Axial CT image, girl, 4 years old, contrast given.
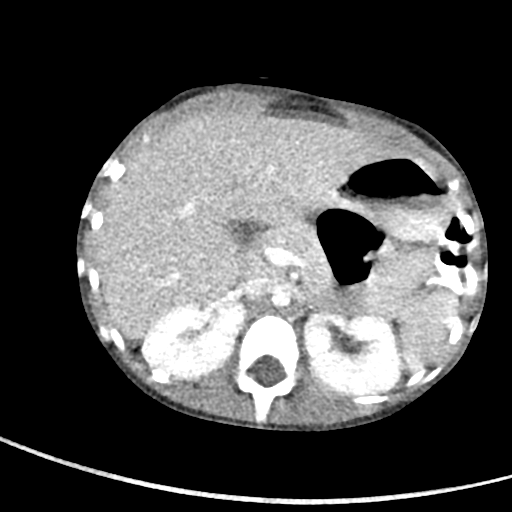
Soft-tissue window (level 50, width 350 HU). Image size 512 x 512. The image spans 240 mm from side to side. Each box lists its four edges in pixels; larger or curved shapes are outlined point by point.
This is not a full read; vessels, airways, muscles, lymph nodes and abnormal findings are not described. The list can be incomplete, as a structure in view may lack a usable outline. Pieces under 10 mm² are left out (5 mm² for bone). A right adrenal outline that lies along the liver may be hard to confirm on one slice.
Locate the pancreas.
At left=251, top=253, right=272, bottom=275; outline (293, 224) (303, 224) (313, 230) (335, 286) (349, 300) (359, 304) (374, 305) (411, 290) (425, 289) (426, 292) (395, 317) (329, 313) (316, 308) (310, 302) (302, 284) (303, 259) (284, 247) (262, 243) (262, 236) (267, 230).
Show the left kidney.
Outline (361, 316) (379, 318) (392, 329) (401, 358) (400, 379) (394, 387) (382, 393) (343, 394) (332, 391) (316, 378) (311, 369) (304, 324) (308, 321) (325, 324) (334, 350) (358, 354) (364, 345) (350, 336) (347, 324).
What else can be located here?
Liver: outline (218, 115) (265, 116) (323, 124) (397, 148) (403, 153) (373, 157) (348, 170) (325, 190) (302, 221) (265, 226) (248, 215) (229, 219) (225, 225) (228, 239) (249, 250) (247, 278) (207, 301) (172, 305) (160, 313) (139, 341) (132, 345) (123, 338) (112, 320) (100, 279) (100, 242) (110, 198) (127, 168) (159, 135) (182, 122)
Right kidney: outline (231, 301) (242, 302) (245, 315) (230, 354) (212, 372) (195, 377) (177, 376) (157, 369) (143, 357) (141, 348) (146, 334) (153, 323) (171, 308) (183, 304) (196, 304) (200, 307) (199, 323) (189, 334) (192, 337) (200, 333) (221, 308)
Gallbladder: outline (235, 218) (245, 218) (253, 223) (256, 231) (256, 236) (252, 242) (241, 244) (233, 241) (230, 238) (228, 234) (228, 223)
Vertebral canal: outline (262, 356) (272, 356) (281, 363) (283, 368) (283, 374) (277, 382) (265, 385) (257, 382) (253, 377) (251, 373) (251, 366) (255, 360)
Small bowel: outline (334, 207) (362, 215) (396, 241) (426, 246) (430, 268) (423, 280) (376, 303) (363, 303) (346, 296) (332, 275) (314, 226) (319, 212)
Stomach: outline (391, 155) (417, 160) (448, 186) (448, 218) (440, 233) (432, 239) (405, 241) (355, 209) (318, 205) (326, 192) (351, 170)
Spleen: outline (438, 289) (448, 289) (456, 295) (458, 305) (455, 316) (447, 336) (434, 358) (421, 369) (408, 374) (405, 370) (400, 344) (400, 317) (418, 300)
Large bowel: outline (453, 213) (459, 215) (472, 239) (466, 269) (466, 285) (462, 295) (459, 295) (449, 287) (428, 288) (425, 285) (432, 268) (431, 247) (445, 230)
Bone: left=79, top=260, right=84, bottom=272; left=82, top=204, right=91, bottom=217; left=89, top=269, right=98, bottom=290; left=91, top=211, right=103, bottom=230; left=101, top=327, right=123, bottom=349; left=104, top=160, right=125, bottom=181; left=151, top=369, right=168, bottom=383; outline (263, 318) (280, 318) (291, 327) (295, 336) (298, 357) (294, 369) (294, 383) (290, 390) (285, 394) (276, 395) (270, 402) (265, 417) (258, 420) (253, 394) (241, 389) (237, 378) (240, 371) (240, 350) (246, 333) (253, 324) with a hole (265, 353) (278, 358) (288, 375) (284, 380) (267, 388) (257, 384) (244, 373) (245, 369) (257, 357); left=354, top=395, right=387, bottom=404; left=408, top=368, right=440, bottom=385; left=449, top=180, right=458, bottom=190; left=449, top=317, right=462, bottom=344; left=460, top=213, right=474, bottom=233; left=467, top=270, right=478, bottom=290; left=468, top=314, right=479, bottom=333
Body surface (skin): outline (227, 81) (276, 84) (394, 112) (416, 123) (438, 140) (467, 177) (481, 213) (487, 245) (487, 289) (481, 316) (464, 353) (451, 370) (396, 413) (365, 425) (332, 431) (277, 431) (205, 421) (175, 411) (144, 393) (122, 373) (96, 337) (84, 311) (76, 270) (78, 222) (94, 177) (124, 136) (161, 103) (188, 88)